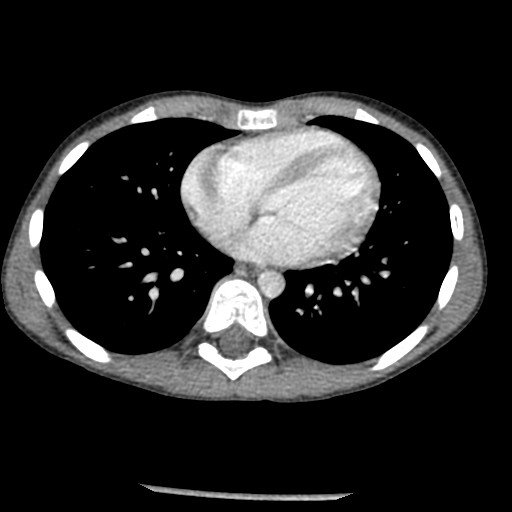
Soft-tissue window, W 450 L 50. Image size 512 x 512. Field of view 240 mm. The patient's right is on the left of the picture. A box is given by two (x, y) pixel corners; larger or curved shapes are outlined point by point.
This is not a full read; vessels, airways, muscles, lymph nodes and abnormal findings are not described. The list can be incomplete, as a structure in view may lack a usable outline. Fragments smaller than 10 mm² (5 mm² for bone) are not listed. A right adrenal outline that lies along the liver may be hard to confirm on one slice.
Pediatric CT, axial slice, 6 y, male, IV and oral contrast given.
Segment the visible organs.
Right lung: outline (164, 118) (192, 118) (235, 132) (201, 149) (188, 163) (179, 183) (179, 198) (190, 224) (212, 247) (230, 258) (232, 265) (231, 270) (213, 284) (203, 312) (180, 339) (154, 351) (121, 353) (81, 333) (62, 311) (42, 265) (40, 242) (44, 212) (60, 178) (95, 142) (126, 126) with a hole (175, 267) (181, 267) (184, 276) (172, 282) (169, 274) with a hole (151, 271) (158, 273) (157, 280) (143, 283) (142, 278) with a hole (154, 284) (160, 295) (153, 302) (147, 292)
Heart: outline (308, 125) (327, 128) (343, 136) (363, 153) (376, 174) (378, 201) (361, 242) (337, 259) (302, 268) (240, 260) (219, 252) (196, 228) (181, 198) (180, 185) (190, 163) (208, 146) (228, 138)
Spinal canal: (219, 325)-(250, 357)
Esophagus: (235, 261)-(264, 277)
Left lung: outline (320, 116) (343, 116) (375, 124) (406, 140) (438, 181) (449, 212) (451, 257) (429, 311) (400, 341) (374, 357) (354, 363) (328, 363) (300, 353) (281, 337) (269, 312) (270, 302) (286, 287) (284, 274) (288, 270) (336, 265) (348, 256) (356, 256) (379, 209) (381, 182) (369, 156) (347, 137) (314, 123)
Skeleton: (29, 210)-(42, 246); (34, 270)-(54, 306); (59, 142)-(87, 173); outline (69, 329) (77, 332) (100, 346) (107, 354) (109, 360) (101, 362) (92, 359) (84, 354) (68, 337) (66, 331); (131, 107)-(156, 122); outline (202, 343) (207, 343) (213, 346) (217, 353) (225, 359) (243, 359) (257, 347) (261, 347) (266, 350) (270, 356) (270, 359) (269, 361) (247, 369) (235, 379) (231, 379) (218, 367) (200, 355) (199, 346); (204, 279)-(266, 335); (237, 110)-(276, 129); (355, 108)-(377, 123); outline (422, 326) (426, 326) (425, 333) (408, 352) (384, 368) (373, 369) (380, 358) (387, 351); (416, 144)-(441, 176); outline (453, 266) (457, 268) (457, 279) (450, 298) (441, 308) (438, 302) (440, 288) (446, 275); (450, 204)-(463, 239)
Outer skin contour: outline (176, 90) (207, 92) (249, 101) (273, 100) (309, 92) (346, 92) (387, 104) (420, 124) (451, 159) (471, 198) (481, 228) (487, 277) (481, 304) (472, 319) (431, 355) (386, 381) (352, 393) (304, 402) (207, 401) (171, 397) (104, 377) (35, 343) (15, 324) (1, 301) (0, 271) (1, 251) (32, 187) (57, 148) (84, 123) (135, 98)